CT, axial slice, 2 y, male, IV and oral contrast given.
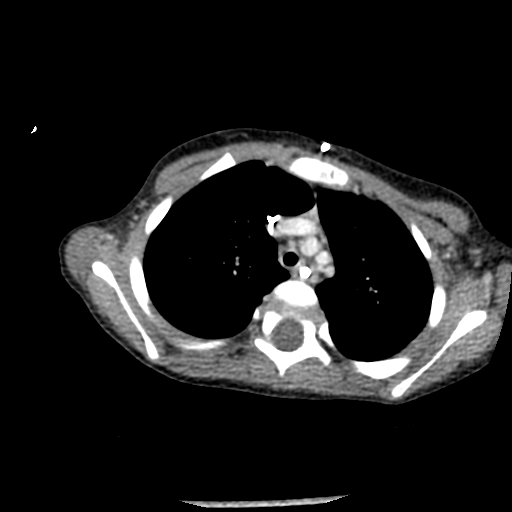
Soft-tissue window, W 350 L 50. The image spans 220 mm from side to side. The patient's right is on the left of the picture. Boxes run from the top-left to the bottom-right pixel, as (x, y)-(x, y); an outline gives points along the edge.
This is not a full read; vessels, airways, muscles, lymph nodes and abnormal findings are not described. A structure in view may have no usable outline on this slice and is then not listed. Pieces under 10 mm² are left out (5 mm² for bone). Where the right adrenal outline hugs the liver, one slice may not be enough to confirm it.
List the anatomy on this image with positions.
| Organ or tissue | Where |
|---|---|
| Spinal canal | (271, 317)-(304, 353) |
| Right lung | outline (245, 162) (260, 162) (266, 168) (276, 168) (290, 177) (291, 212) (265, 213) (263, 216) (263, 227) (275, 243) (275, 260) (287, 276) (261, 297) (249, 320) (236, 333) (224, 337) (196, 335) (169, 321) (156, 306) (144, 273) (146, 249) (154, 231) (179, 200) (213, 176) with a hole (235, 255) (242, 258) (238, 274) (234, 277) (231, 268); 33.0 cm² |
| Left lung | (300, 183)-(313, 210); outline (321, 190) (361, 196) (385, 206) (405, 227) (429, 270) (431, 301) (425, 322) (401, 348) (386, 357) (368, 361) (349, 357) (338, 348) (330, 334) (330, 322) (316, 292) (320, 284) (336, 274) (334, 256) (318, 209); 26.8 cm² |
| Thymus | outline (312, 185) (316, 188) (318, 222) (308, 215) (304, 214) (312, 210) (315, 205) |
| Esophagus | (295, 261)-(315, 282) |
| Bones | outline (97, 261) (106, 265) (112, 273) (119, 290) (122, 293) (129, 308) (145, 334) (153, 344) (157, 353) (157, 357) (152, 358) (148, 354) (146, 343) (142, 333) (129, 316) (116, 290) (103, 278) (94, 273) (92, 265) (94, 262); outline (133, 258) (136, 258) (141, 266) (147, 293) (146, 305) (149, 311) (148, 314) (139, 304) (131, 286) (130, 264); (146, 198)-(171, 232); (187, 342)-(219, 348); (202, 153)-(234, 178); outline (302, 320) (308, 320) (313, 324) (315, 328) (314, 337) (319, 346) (328, 356) (329, 361) (326, 364) (317, 356) (309, 356) (291, 364) (281, 374) (275, 362) (255, 344) (255, 340) (261, 339) (282, 352) (293, 352) (301, 347) (304, 342) (304, 325) (301, 321); (262, 312)-(281, 334); (275, 281)-(316, 306); (290, 158)-(347, 184); (319, 323)-(331, 344); (355, 358)-(408, 378); outline (472, 311) (483, 311) (486, 316) (485, 319) (479, 325) (466, 332) (448, 345) (410, 383) (400, 395) (393, 395) (392, 391) (397, 385) (415, 374) (434, 358) (450, 338) (461, 319) (468, 312); (412, 225)-(430, 257); (430, 287)-(444, 326) |
| Skin surface | outline (244, 127) (296, 132) (339, 144) (439, 184) (466, 200) (494, 233) (510, 242) (511, 279) (507, 300) (510, 305) (493, 349) (479, 369) (447, 387) (403, 403) (279, 398) (172, 379) (139, 361) (100, 326) (64, 277) (60, 266) (64, 239) (77, 227) (122, 207) (157, 162) (175, 147) (204, 134) |